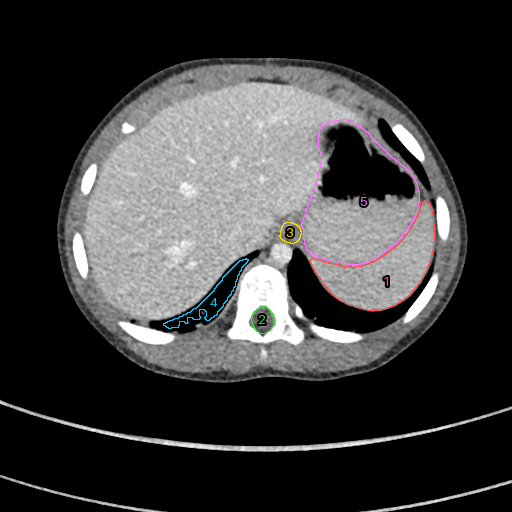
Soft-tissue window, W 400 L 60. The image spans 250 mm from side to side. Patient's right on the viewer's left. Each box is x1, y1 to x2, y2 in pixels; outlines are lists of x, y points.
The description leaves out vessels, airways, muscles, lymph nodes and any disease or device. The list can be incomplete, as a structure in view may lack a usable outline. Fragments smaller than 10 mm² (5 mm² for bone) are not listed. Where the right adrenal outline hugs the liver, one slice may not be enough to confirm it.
Axial CT image, male aged 4, contrast given.
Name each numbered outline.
1: spleen
2: spinal canal
3: esophagus
4: right lung
5: stomach
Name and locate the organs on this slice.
- Spinal canal: outline [261, 306, 266, 306, 270, 310, 274, 319, 273, 326, 266, 333, 259, 333, 256, 331, 251, 322, 252, 314, 257, 308]
- Right lung: outline [245, 258, 248, 260, 241, 268, 231, 294, 216, 315, 209, 320, 206, 320, 204, 318, 206, 312, 203, 309, 200, 309, 199, 319, 188, 317, 188, 322, 185, 323, 183, 321, 180, 321, 178, 327, 168, 328, 163, 325, 163, 323, 177, 318, 195, 308, 214, 289, 222, 277, 239, 260]; 3.3 cm²
- Left lung: outline [296, 252, 304, 258, 319, 287, 332, 300, 342, 306, 365, 314, 379, 314, 393, 310, 408, 301, 410, 301, 409, 305, 392, 321, 368, 331, 360, 331, 355, 327, 333, 327, 320, 323, 316, 315, 306, 314, 304, 308, 292, 294, 288, 269]; outline [382, 123, 384, 123, 387, 126, 390, 132, 397, 139, 397, 141, 417, 161, 423, 174, 423, 178, 419, 175, 419, 173, 413, 167, 412, 164, 400, 152, 400, 150, 397, 149, 384, 136, 381, 129]; 8.2 cm²
- Esophagus: x1=279 y1=222 x2=301 y2=243
- Liver: outline [242, 83, 280, 84, 308, 90, 352, 110, 358, 118, 355, 121, 335, 117, 317, 126, 319, 159, 311, 192, 305, 202, 289, 215, 277, 218, 263, 240, 233, 260, 196, 301, 173, 315, 158, 319, 139, 318, 121, 311, 96, 286, 86, 250, 86, 221, 101, 167, 127, 138, 155, 115, 199, 94]; 92.7 cm²
- Spleen: outline [424, 200, 432, 209, 433, 250, 428, 267, 412, 292, 395, 305, 381, 310, 355, 307, 336, 298, 321, 281, 310, 259, 350, 267, 372, 262, 403, 238]; 14.1 cm²
- Stomach: outline [339, 119, 349, 120, 368, 132, 411, 173, 419, 191, 417, 211, 402, 236, 377, 257, 360, 264, 331, 261, 310, 253, 304, 244, 301, 226, 320, 166, 319, 128]; 28.9 cm²
- Bones: outline [77, 233, 80, 235, 82, 239, 86, 255, 87, 273, 85, 277, 83, 277, 79, 272, 73, 253, 73, 239]; x1=81 y1=164 x2=96 y2=194; outline [120, 322, 127, 322, 137, 326, 146, 327, 167, 333, 172, 335, 173, 338, 171, 341, 164, 344, 147, 343, 137, 339, 128, 333, 119, 324]; x1=122 y1=123 x2=134 y2=133; outline [261, 264, 276, 269, 285, 279, 288, 315, 303, 333, 303, 338, 297, 344, 284, 339, 256, 342, 248, 339, 233, 339, 228, 335, 238, 310, 240, 284, 255, 266] with a hole [260, 305, 266, 305, 275, 316, 275, 325, 263, 337, 248, 324, 252, 312]; outline [313, 325, 344, 332, 351, 332, 359, 335, 360, 338, 352, 342, 335, 342, 323, 338, 316, 333, 311, 327]; outline [397, 124, 401, 125, 407, 130, 418, 143, 423, 152, 423, 160, 417, 158, 403, 144, 393, 131, 393, 127]; outline [435, 274, 437, 276, 437, 283, 431, 297, 413, 318, 409, 321, 404, 321, 410, 307]; outline [439, 197, 445, 202, 449, 214, 449, 230, 447, 237, 445, 239, 443, 239, 440, 236, 437, 227, 436, 201]
- Skin surface: outline [210, 57, 315, 59, 356, 70, 399, 98, 416, 116, 438, 149, 456, 186, 465, 215, 467, 246, 463, 269, 449, 301, 436, 320, 412, 344, 383, 365, 365, 373, 329, 381, 270, 378, 206, 383, 177, 379, 145, 369, 124, 356, 93, 327, 74, 301, 60, 262, 57, 221, 62, 193, 78, 153, 103, 117, 139, 83, 169, 66]